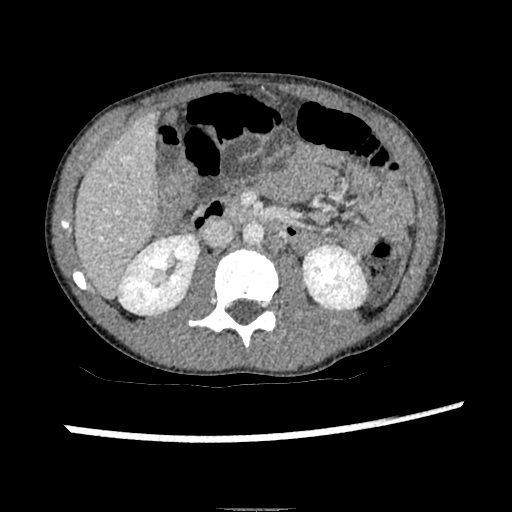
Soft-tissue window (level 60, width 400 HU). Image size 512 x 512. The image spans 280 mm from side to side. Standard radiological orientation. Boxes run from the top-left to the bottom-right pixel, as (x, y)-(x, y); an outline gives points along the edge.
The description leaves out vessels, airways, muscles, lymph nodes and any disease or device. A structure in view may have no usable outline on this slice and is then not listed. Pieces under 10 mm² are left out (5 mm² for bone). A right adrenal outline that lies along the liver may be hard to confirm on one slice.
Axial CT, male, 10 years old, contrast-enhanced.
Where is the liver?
Outline (156, 110) (159, 111) (155, 127) (158, 195) (153, 232) (127, 262) (119, 277) (115, 296) (106, 299) (92, 281) (76, 247) (75, 215) (80, 185) (91, 166) (130, 125); 30.7 cm².
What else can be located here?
- Spinal canal: outline (239, 299) (251, 299) (256, 301) (259, 305) (260, 310) (256, 318) (244, 325) (238, 323) (227, 311) (234, 302)
- Gallbladder: (162, 109)-(178, 124)
- Pancreas: outline (228, 197) (236, 197) (239, 203) (243, 206) (248, 207) (254, 215) (253, 220) (245, 223) (240, 230) (236, 230) (233, 224) (226, 218) (229, 212) (229, 203) (227, 200); 1.8 cm²
- Duodenum: outline (216, 197) (222, 198) (228, 205) (227, 211) (223, 217) (210, 219) (197, 232) (186, 232) (179, 230) (182, 226) (191, 222) (200, 213) (205, 204) (209, 200); 2.3 cm²
- Small intestine: outline (242, 84) (271, 85) (301, 98) (340, 108) (361, 118) (379, 135) (398, 160) (411, 188) (415, 223) (409, 255) (401, 241) (383, 235) (376, 236) (360, 256) (336, 243) (316, 245) (302, 256) (293, 249) (286, 229) (288, 225) (329, 234) (335, 223) (362, 225) (366, 222) (349, 207) (359, 198) (357, 195) (348, 198) (351, 180) (341, 169) (330, 189) (298, 204) (276, 201) (248, 188) (238, 195) (214, 195) (198, 203) (199, 174) (184, 154) (183, 146) (159, 174) (157, 129) (160, 125) (172, 126) (177, 122) (182, 103) (185, 103) (185, 124) (199, 126) (220, 150) (246, 136) (270, 136) (284, 125) (285, 116) (279, 108) (258, 95) (236, 88) with a hole (377, 180) (382, 183) (383, 190) (366, 198) (363, 187); 62.3 cm²
- Large intestine: outline (180, 151) (193, 166) (197, 174) (198, 184) (195, 199) (183, 221) (173, 232) (154, 239) (159, 215) (160, 179) (174, 163); outline (219, 91) (234, 91) (255, 96) (279, 110) (283, 115) (283, 123) (268, 135) (243, 135) (220, 148) (201, 125) (189, 125) (185, 119) (186, 105) (190, 100); outline (379, 237) (401, 244) (405, 250) (406, 261) (393, 293) (377, 307) (368, 309) (364, 303) (369, 294) (369, 283) (361, 260) (367, 249); 24.9 cm²
- Right kidney: outline (184, 234) (194, 235) (200, 248) (182, 300) (173, 308) (152, 315) (140, 315) (124, 308) (117, 291) (131, 261) (148, 245) (163, 238); 14.2 cm²
- Left kidney: outline (328, 245) (337, 246) (350, 252) (363, 271) (367, 283) (367, 293) (364, 300) (356, 307) (351, 309) (326, 307) (312, 297) (304, 283) (302, 267) (306, 254) (315, 248); 10.0 cm²
- Bones: (73, 272)-(86, 289); outline (242, 249) (265, 256) (273, 264) (278, 280) (275, 291) (264, 305) (261, 300) (239, 297) (224, 308) (224, 311) (240, 325) (251, 323) (267, 311) (273, 313) (275, 318) (273, 328) (254, 329) (247, 346) (234, 328) (228, 327) (218, 332) (205, 325) (191, 326) (188, 323) (190, 320) (202, 320) (215, 309) (217, 295) (214, 283) (218, 266) (227, 255)
- Skin surface: outline (215, 72) (292, 74) (350, 90) (389, 111) (410, 130) (437, 178) (443, 201) (445, 233) (439, 265) (424, 298) (409, 318) (386, 339) (317, 373) (298, 377) (246, 374) (186, 376) (156, 369) (122, 353) (103, 339) (72, 305) (52, 270) (45, 240) (48, 195) (58, 164) (80, 130) (97, 113) (118, 100) (178, 78)